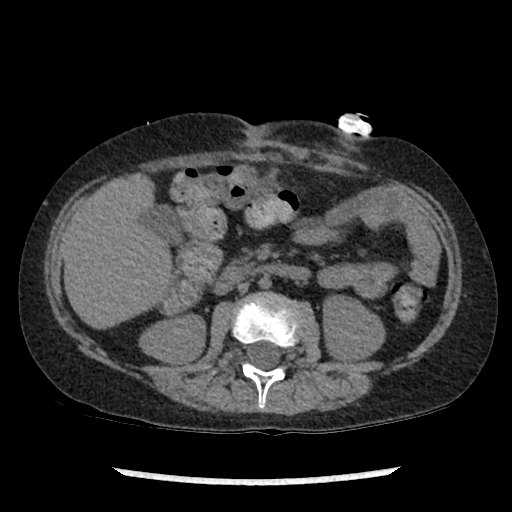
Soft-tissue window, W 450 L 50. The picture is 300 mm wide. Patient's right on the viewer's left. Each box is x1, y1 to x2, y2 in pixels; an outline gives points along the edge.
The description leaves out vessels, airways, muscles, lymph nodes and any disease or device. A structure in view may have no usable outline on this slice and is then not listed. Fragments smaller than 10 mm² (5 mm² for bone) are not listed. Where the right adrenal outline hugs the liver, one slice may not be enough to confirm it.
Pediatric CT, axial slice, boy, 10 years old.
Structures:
| Organ or tissue | Where |
|---|---|
| Liver | outline [133, 174, 144, 175, 150, 180, 153, 199, 135, 213, 132, 222, 166, 245, 171, 255, 171, 271, 158, 303, 114, 325, 96, 328, 85, 322, 68, 300, 64, 279, 66, 239, 74, 218, 90, 198, 108, 184] |
| Gallbladder | x1=134 y1=205 x2=182 y2=244 |
| Right kidney | outline [187, 313, 198, 314, 205, 324, 205, 344, 203, 350, 196, 358, 184, 363, 171, 363, 156, 359, 139, 347, 139, 337, 149, 326, 162, 319] |
| Large bowel | outline [222, 164, 250, 165, 260, 176, 264, 176, 270, 166, 275, 166, 277, 179, 299, 197, 299, 211, 285, 223, 277, 222, 265, 230, 258, 230, 246, 224, 243, 209, 234, 211, 221, 204, 219, 206, 226, 214, 228, 226, 224, 236, 217, 241, 223, 255, 213, 284, 205, 287, 194, 306, 179, 313, 163, 314, 158, 305, 172, 278, 175, 249, 188, 239, 176, 211, 177, 205, 170, 199, 169, 188, 174, 176, 184, 168, 192, 167, 205, 173]; x1=389 y1=279 x2=428 y2=324 |
| Duodenum | outline [272, 264, 302, 267, 310, 272, 310, 276, 307, 279, 295, 279, 268, 272, 258, 272, 240, 280, 225, 293, 216, 294, 214, 292, 214, 286, 218, 277, 223, 269, 227, 266, 237, 265, 247, 268, 255, 268, 263, 265] |
| Pancreas | x1=231 y1=256 x2=259 y2=267 |
| Vertebral canal | x1=247 y1=342 x2=280 y2=369 |
| Small bowel | outline [377, 186, 392, 187, 403, 193, 435, 230, 440, 255, 432, 286, 407, 275, 406, 268, 413, 257, 404, 229, 397, 222, 376, 231, 358, 220, 348, 229, 344, 240, 336, 245, 292, 241, 290, 224, 296, 218, 320, 215, 341, 200]; x1=316 y1=261 x2=399 y2=298 |
| Left kidney | outline [331, 293, 347, 294, 356, 298, 383, 322, 385, 337, 380, 346, 370, 355, 355, 361, 342, 361, 332, 357, 326, 350, 323, 341, 322, 306, 325, 297] |
| Bone | x1=234 y1=303 x2=293 y2=345; outline [246, 364, 253, 366, 264, 372, 269, 372, 278, 368, 283, 373, 283, 377, 281, 379, 276, 380, 269, 386, 265, 395, 265, 400, 262, 404, 259, 400, 260, 393, 256, 383, 244, 373, 244, 366] |
| Body surface (skin) | outline [189, 112, 223, 113, 255, 123, 309, 119, 337, 127, 345, 135, 356, 138, 358, 134, 372, 137, 381, 134, 419, 148, 449, 176, 479, 226, 491, 259, 497, 290, 497, 318, 489, 353, 474, 380, 453, 402, 424, 415, 345, 431, 205, 433, 165, 429, 102, 413, 66, 396, 51, 382, 26, 344, 18, 306, 22, 251, 39, 207, 61, 175, 98, 144, 136, 126] |